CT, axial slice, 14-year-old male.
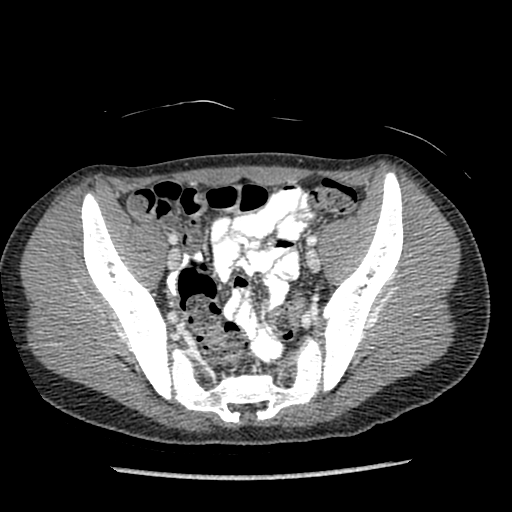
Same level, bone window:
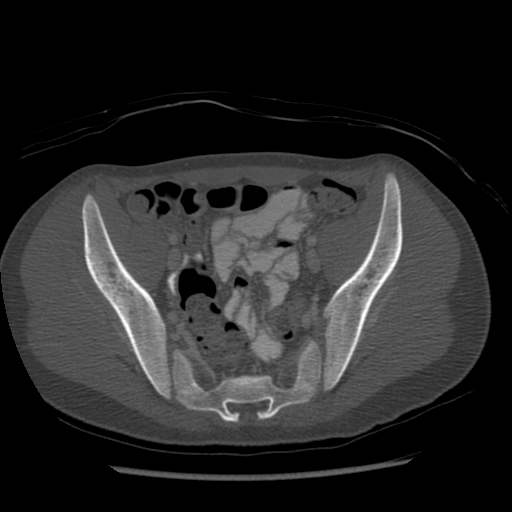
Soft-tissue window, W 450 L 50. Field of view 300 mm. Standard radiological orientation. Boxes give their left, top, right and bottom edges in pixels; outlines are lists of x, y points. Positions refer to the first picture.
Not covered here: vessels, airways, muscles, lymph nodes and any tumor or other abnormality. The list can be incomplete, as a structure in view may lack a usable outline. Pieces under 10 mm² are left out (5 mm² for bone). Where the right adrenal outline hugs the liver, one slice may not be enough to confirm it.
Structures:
[{"structure": "small intestine", "location": ["outline (160, 179) (173, 179) (201, 190) (245, 183) (258, 184) (272, 192) (286, 183) (306, 189) (306, 204) (315, 213) (316, 220) (298, 243) (299, 276) (289, 285) (285, 298) (265, 316) (267, 327) (284, 348) (283, 354) (272, 363) (262, 361) (252, 352) (247, 330) (224, 312) (231, 286) (229, 282) (223, 283) (214, 269) (210, 237) (211, 222) (224, 213) (208, 209) (197, 219) (187, 214) (187, 219) (203, 231) (203, 243) (200, 257) (192, 256) (184, 262) (181, 237) (175, 228) (141, 222) (129, 214) (126, 201) (130, 192)", "left=165, top=269, right=176, bottom=308"]},
{"structure": "large intestine", "location": ["outline (190, 258) (204, 263) (209, 268) (216, 283) (217, 298) (223, 316) (228, 321) (237, 323) (249, 341) (250, 352) (246, 356) (221, 363) (210, 363) (201, 354) (180, 315) (176, 293) (177, 274)", "left=268, top=293, right=307, bottom=340", "left=307, top=176, right=358, bottom=215"]},
{"structure": "skeleton", "location": ["outline (389, 173) (397, 180) (401, 195) (403, 237) (400, 257) (393, 274) (373, 299) (354, 354) (333, 387) (324, 390) (322, 376) (317, 390) (307, 402) (282, 407) (272, 417) (264, 419) (259, 419) (257, 412) (267, 409) (269, 401) (266, 399) (228, 402) (227, 408) (232, 413) (239, 413) (236, 422) (227, 422) (213, 411) (188, 409) (176, 399) (173, 383) (169, 386) (171, 396) (168, 399) (155, 389) (144, 373) (120, 319) (97, 290) (86, 267) (81, 209) (88, 194) (93, 196) (100, 209) (117, 254) (151, 295) (165, 324) (167, 367) (170, 370) (174, 364) (172, 353) (177, 349) (185, 352) (183, 355) (191, 364) (196, 383) (206, 392) (224, 379) (243, 375) (268, 375) (276, 387) (286, 390) (295, 383) (297, 358) (303, 351) (301, 347) (316, 343) (321, 361) (325, 361) (324, 332) (329, 319) (323, 315) (324, 308) (368, 252) (381, 211) (384, 180)", "left=210, top=372, right=214, bottom=376"]},
{"structure": "outer skin contour", "location": ["outline (245, 152) (284, 152) (325, 158) (386, 154) (406, 161) (430, 181) (468, 224) (487, 276) (490, 298) (487, 336) (469, 371) (434, 400) (390, 421) (356, 435) (303, 443) (263, 446) (154, 443) (95, 427) (50, 404) (28, 372) (1, 298) (1, 248) (21, 217) (55, 185) (88, 166) (143, 166) (192, 156)"]}]